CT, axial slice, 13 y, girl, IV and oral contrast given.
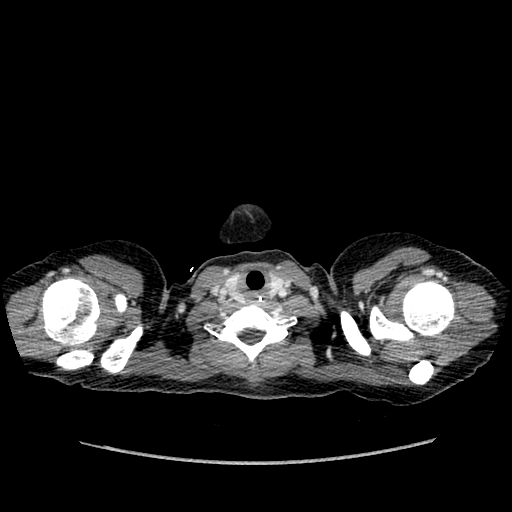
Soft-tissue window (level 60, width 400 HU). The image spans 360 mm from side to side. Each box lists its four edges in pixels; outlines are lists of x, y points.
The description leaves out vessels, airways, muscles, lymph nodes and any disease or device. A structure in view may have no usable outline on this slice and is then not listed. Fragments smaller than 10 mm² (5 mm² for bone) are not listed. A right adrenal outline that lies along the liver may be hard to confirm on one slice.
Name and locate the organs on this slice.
| Label | Position |
|---|---|
| Spinal canal | outline (245, 329) (258, 330) (260, 333) (259, 340) (255, 343) (246, 343) (242, 341) (240, 333) |
| Esophagus | outline (253, 292) (266, 294) (268, 297) (267, 302) (259, 305) (248, 302) (245, 297) (249, 293) |
| Skeleton | outline (69, 278) (79, 280) (91, 288) (100, 309) (100, 313) (94, 322) (96, 325) (94, 333) (86, 340) (72, 345) (48, 335) (44, 327) (42, 311) (46, 290) (52, 284); outline (75, 350) (85, 350) (92, 354) (93, 357) (91, 361) (88, 364) (75, 368) (66, 368) (57, 363) (58, 358); outline (138, 326) (140, 326) (141, 328) (141, 334) (135, 342) (124, 366) (119, 371) (116, 372) (112, 372) (103, 367) (101, 364) (103, 354) (110, 348) (116, 340) (126, 338); left=115, top=294, right=126, bottom=311; outline (250, 305) (261, 308) (274, 318) (282, 319) (288, 316) (294, 316) (296, 319) (293, 325) (289, 325) (286, 328) (286, 336) (278, 342) (265, 345) (252, 360) (235, 344) (221, 340) (204, 328) (206, 323) (221, 324) (234, 312) with a hole (246, 326) (255, 326) (265, 330) (266, 333) (259, 342) (248, 346) (236, 336) (236, 333); outline (343, 312) (346, 312) (350, 315) (355, 322) (360, 334) (369, 346) (370, 351) (367, 355) (361, 354) (356, 351) (349, 344) (341, 323) (341, 316); outline (374, 307) (376, 307) (388, 320) (402, 324) (412, 334) (412, 336) (407, 341) (392, 338) (376, 338) (370, 328) (370, 315); outline (430, 281) (444, 287) (451, 295) (453, 317) (439, 332) (424, 335) (411, 328) (406, 322) (403, 311) (403, 300) (406, 294) (416, 284); outline (422, 360) (426, 360) (430, 363) (433, 368) (433, 372) (425, 382) (416, 383) (410, 379) (409, 373) (410, 370) |
| Outer skin contour | outline (243, 204) (259, 207) (269, 218) (269, 230) (262, 241) (263, 246) (285, 252) (305, 264) (328, 265) (353, 242) (386, 232) (414, 234) (468, 256) (492, 273) (508, 293) (489, 357) (464, 380) (412, 405) (372, 401) (344, 391) (317, 397) (276, 399) (255, 399) (229, 393) (100, 391) (37, 375) (26, 366) (16, 345) (1, 294) (2, 284) (12, 274) (59, 250) (105, 240) (123, 240) (147, 250) (166, 277) (178, 282) (228, 249) (220, 230) (231, 211) |